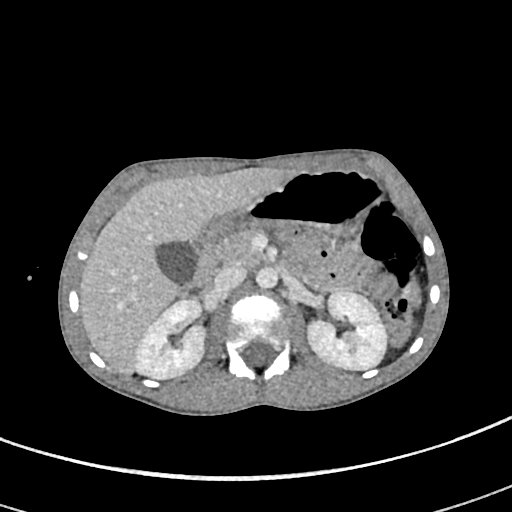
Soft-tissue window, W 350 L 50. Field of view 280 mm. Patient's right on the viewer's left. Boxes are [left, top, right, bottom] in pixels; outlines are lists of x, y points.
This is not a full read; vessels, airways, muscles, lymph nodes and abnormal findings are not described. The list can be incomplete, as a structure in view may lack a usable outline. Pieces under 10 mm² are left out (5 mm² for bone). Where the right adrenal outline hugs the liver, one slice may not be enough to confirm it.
Axial CT, boy, 8 years old, contrast given.
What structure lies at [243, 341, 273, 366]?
Vertebral canal.
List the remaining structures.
Liver: outline 250,167 296,171 250,200 212,218 191,236 182,240 161,240 153,246 153,263 176,286 175,297 148,322 137,338 131,358 133,373 129,376 117,373 88,339 79,301 82,272 100,230 135,192 149,182 220,174; area 49.3 cm²
Gallbladder: [154, 241, 198, 285]; area 4.6 cm²
Stomach: outline 332,168 367,172 375,176 385,190 384,195 364,211 350,234 341,236 308,225 285,224 245,227 217,241 207,238 206,231 217,218 248,204 302,171; area 21.9 cm²
Pancreas: outline 248,228 262,228 264,231 263,234 257,234 249,241 250,246 254,250 261,253 262,255 260,260 252,266 239,264 227,266 215,275 212,275 209,270 208,261 212,246 229,235; area 4.9 cm²
Duodenum: outline 202,231 204,233 205,238 211,243 206,258 207,271 211,280 211,288 204,296 198,299 178,297 178,287 184,287 190,284 195,279 198,273 200,266 200,255 188,241; area 3.3 cm²
Small bowel: outline 284,226 304,226 332,236 353,239 362,256 394,278 393,288 376,303 363,293 350,289 334,289 326,295 314,291 280,263 279,249 270,240 270,235 274,228; area 16.7 cm²
Large bowel: outline 384,198 393,203 422,247 419,277 423,302 413,334 402,349 390,346 389,335 378,308 378,304 394,290 397,280 364,255 356,240 356,232 365,213; area 17.3 cm²
Right kidney: outline 181,299 196,300 202,307 201,314 190,324 192,326 200,324 205,329 204,354 201,360 187,372 171,379 153,379 137,373 134,367 134,355 142,334 162,311 with a hole 184,329 180,347 174,348 166,337; area 12.3 cm²
Left kidney: outline 335,291 349,291 365,297 379,314 387,335 387,344 382,359 371,369 349,370 330,365 321,360 309,345 306,329 312,319 332,324 336,329 336,338 340,338 345,331 353,331 356,328 345,315 338,320 328,311 328,297; area 13.4 cm²
Bone: [70, 294, 77, 309]; [92, 355, 101, 365]; [147, 381, 153, 385]; outline 232,342 239,343 237,353 252,373 250,377 239,376 231,371 228,346; [233, 296, 277, 333]; [266, 352, 287, 377]; [367, 371, 374, 376]; [412, 340, 420, 351]; [424, 239, 433, 253]; [430, 288, 439, 301]
Body surface (skin): outline 336,148 369,150 386,158 415,191 441,241 449,274 449,304 435,346 416,369 368,397 330,409 296,411 251,407 223,415 182,415 117,393 91,377 76,362 62,335 58,316 60,272 72,237 84,215 119,172 138,162 160,158 223,156 258,159